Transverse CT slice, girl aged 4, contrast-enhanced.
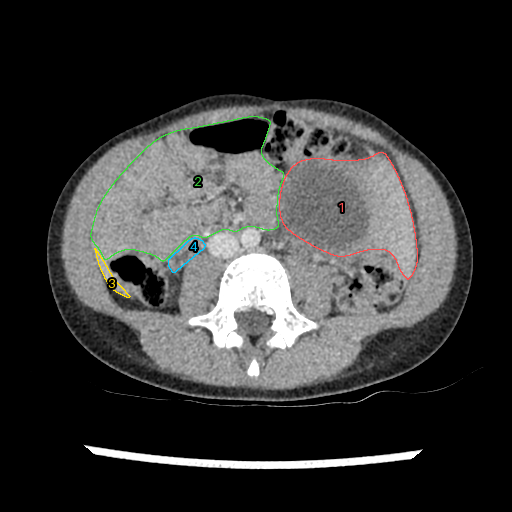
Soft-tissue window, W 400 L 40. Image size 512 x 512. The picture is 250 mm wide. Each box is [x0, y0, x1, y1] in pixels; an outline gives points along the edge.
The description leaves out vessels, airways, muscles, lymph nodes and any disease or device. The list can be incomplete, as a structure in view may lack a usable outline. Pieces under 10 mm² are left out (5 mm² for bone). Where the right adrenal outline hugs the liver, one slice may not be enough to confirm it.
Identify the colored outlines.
1: spleen
2: small intestine
3: liver
4: duodenum
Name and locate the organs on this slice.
Small intestine at outline 248,116 270,121 261,153 283,172 277,195 276,228 267,230 247,226 237,231 222,229 207,237 192,235 163,261 134,249 125,249 103,258 90,236 96,210 114,181 148,145 176,130. Liver at outline 94,248 104,261 114,279 130,296 129,297 126,297 116,292 108,285 98,264. Large intestine at [107, 252, 169, 309]; outline 276,108 286,109 296,118 305,122 349,135 359,147 358,156 355,158 309,156 298,159 286,167 275,164 266,157 263,148 270,131 272,112; outline 374,250 387,252 407,281 401,299 392,307 371,313 345,314 337,311 333,298 338,283 361,253. Duodenum: outline 194,237 203,241 205,244 204,248 175,272 172,272 168,266 168,259 188,240. Spleen at outline 378,152 385,153 393,165 411,212 417,262 408,279 394,257 384,249 333,255 293,234 280,217 281,187 286,174 297,162 310,158 357,160. Bones at outline 250,253 265,254 279,262 288,277 293,306 299,314 316,325 300,333 290,346 281,348 268,344 276,333 271,327 276,316 270,307 263,305 242,306 233,312 236,323 233,331 242,339 239,346 219,347 209,328 189,323 191,318 205,315 216,306 227,267 236,258; [247, 360, 259, 376]. The skin surface is at outline 220,94 245,94 278,101 316,98 356,106 395,129 441,171 454,190 467,220 472,269 459,318 445,341 427,359 393,379 342,395 299,401 232,401 182,395 133,379 96,358 75,338 54,299 47,262 50,221 63,188 82,162 116,135 189,102.